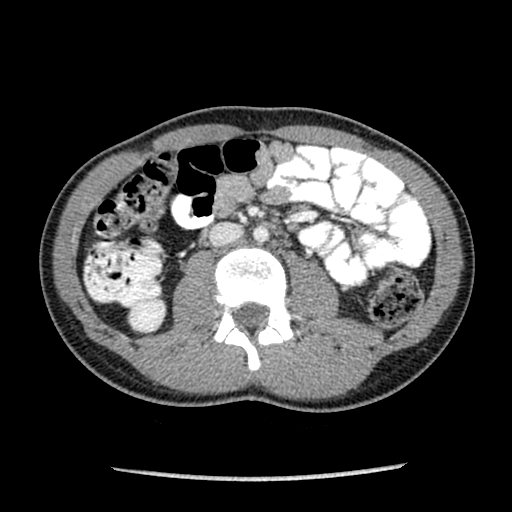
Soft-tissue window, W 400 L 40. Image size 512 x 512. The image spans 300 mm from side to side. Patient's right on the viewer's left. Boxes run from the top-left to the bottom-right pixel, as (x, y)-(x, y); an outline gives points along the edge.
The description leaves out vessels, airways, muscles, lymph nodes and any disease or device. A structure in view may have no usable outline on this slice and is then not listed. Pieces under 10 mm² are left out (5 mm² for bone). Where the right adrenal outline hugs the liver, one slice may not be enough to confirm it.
Pediatric CT, axial slice, boy aged 12, with intravenous and oral contrast.
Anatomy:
- Duodenum: (199, 227)-(208, 247)
- Small intestine: outline (232, 139) (269, 139) (343, 147) (376, 160) (389, 169) (419, 202) (431, 232) (428, 255) (417, 267) (392, 261) (363, 285) (351, 287) (337, 282) (320, 257) (298, 238) (296, 232) (324, 220) (332, 220) (343, 228) (351, 241) (367, 227) (312, 202) (274, 205) (251, 201) (227, 218) (216, 218) (201, 227) (189, 229) (179, 225) (168, 206) (168, 197) (177, 176) (179, 151)
- Large intestine: outline (162, 150) (177, 151) (175, 178) (165, 200) (167, 212) (158, 221) (158, 229) (153, 234) (165, 253) (163, 268) (156, 278) (162, 294) (138, 299) (130, 307) (113, 301) (94, 302) (82, 278) (84, 257) (97, 238) (92, 225) (94, 210) (141, 163); outline (395, 265) (401, 265) (413, 273) (424, 300) (421, 308) (409, 319) (392, 328) (384, 328) (373, 322) (369, 317) (367, 300) (373, 285)
- Right kidney: outline (154, 298) (161, 299) (165, 305) (165, 316) (161, 324) (155, 331) (149, 333) (141, 333) (134, 331) (130, 327) (128, 322) (128, 315) (131, 309) (137, 302) (141, 300)
- Skeleton: outline (241, 248) (263, 250) (280, 264) (285, 278) (284, 307) (290, 317) (288, 322) (292, 332) (289, 339) (280, 343) (261, 344) (258, 335) (268, 325) (270, 308) (249, 300) (229, 307) (227, 311) (234, 326) (246, 336) (257, 352) (260, 364) (254, 370) (249, 368) (247, 352) (241, 346) (227, 344) (223, 340) (219, 342) (214, 338) (226, 310) (226, 306) (216, 299) (220, 294) (215, 278) (216, 268) (223, 257)
- Outer skin contour: outline (216, 106) (299, 106) (340, 114) (406, 145) (451, 188) (471, 232) (475, 258) (473, 286) (465, 313) (452, 338) (410, 383) (378, 401) (329, 413) (297, 411) (259, 401) (181, 407) (153, 403) (116, 389) (85, 367) (65, 344) (44, 301) (38, 262) (44, 225) (58, 194) (83, 164) (103, 150) (170, 118)